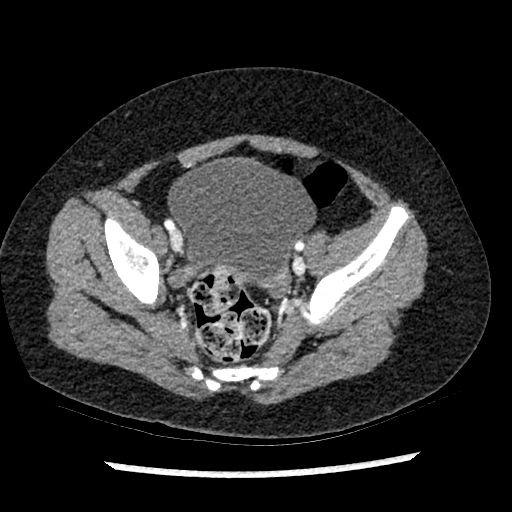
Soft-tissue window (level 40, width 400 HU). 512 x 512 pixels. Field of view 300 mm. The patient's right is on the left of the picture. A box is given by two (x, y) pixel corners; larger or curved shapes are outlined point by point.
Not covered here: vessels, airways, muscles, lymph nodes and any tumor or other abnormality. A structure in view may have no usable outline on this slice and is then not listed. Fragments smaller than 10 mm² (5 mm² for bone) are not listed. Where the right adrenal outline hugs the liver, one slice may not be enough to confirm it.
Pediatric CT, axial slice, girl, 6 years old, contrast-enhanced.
Structures:
Gonads (ovaries): outline (191, 262) (194, 264) (201, 265) (202, 268) (184, 287) (176, 291) (172, 290) (167, 284) (168, 275) (174, 269); (260, 272)-(291, 297)
Urinary bladder: outline (229, 157) (251, 158) (295, 178) (315, 208) (311, 226) (291, 247) (286, 269) (274, 277) (256, 277) (230, 263) (190, 260) (184, 231) (168, 209) (169, 190) (180, 175) (206, 162)
Rectum: outline (213, 269) (227, 270) (237, 275) (252, 298) (271, 315) (269, 338) (260, 352) (249, 360) (236, 363) (215, 361) (203, 352) (196, 338) (187, 289) (203, 272)
Large intestine: outline (282, 157) (299, 160) (308, 164) (324, 160) (335, 161) (346, 168) (349, 176) (343, 189) (335, 200) (328, 207) (321, 209) (315, 204) (300, 179) (277, 167) (276, 163)
Bones: outline (109, 218) (117, 222) (133, 240) (147, 248) (156, 257) (159, 271) (158, 292) (155, 300) (151, 303) (138, 299) (121, 280) (113, 266) (105, 238) (105, 223); (192, 368)-(202, 379); (206, 380)-(219, 390); (214, 367)-(278, 380); (250, 381)-(259, 389); outline (396, 206) (402, 207) (408, 216) (397, 231) (382, 262) (369, 274) (348, 288) (321, 317) (316, 320) (312, 318) (309, 315) (309, 302) (319, 282) (355, 260) (374, 240) (386, 222) (391, 209)
Skin surface: outline (254, 66) (311, 70) (351, 82) (392, 105) (430, 142) (457, 188) (481, 241) (489, 269) (489, 314) (471, 355) (440, 389) (413, 405) (344, 431) (287, 440) (217, 437) (133, 421) (77, 403) (40, 383) (24, 363) (1, 298) (1, 236) (26, 195) (95, 123) (132, 98) (185, 76)